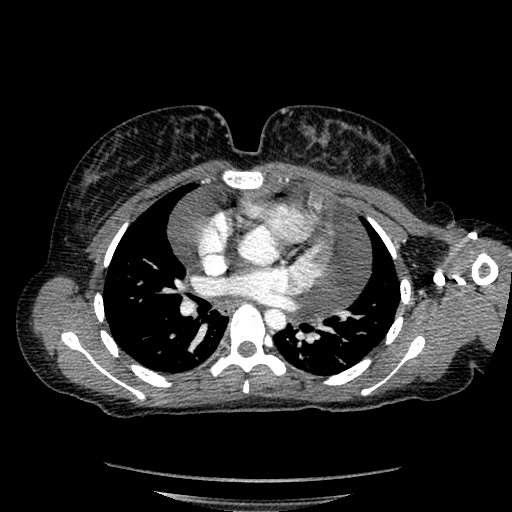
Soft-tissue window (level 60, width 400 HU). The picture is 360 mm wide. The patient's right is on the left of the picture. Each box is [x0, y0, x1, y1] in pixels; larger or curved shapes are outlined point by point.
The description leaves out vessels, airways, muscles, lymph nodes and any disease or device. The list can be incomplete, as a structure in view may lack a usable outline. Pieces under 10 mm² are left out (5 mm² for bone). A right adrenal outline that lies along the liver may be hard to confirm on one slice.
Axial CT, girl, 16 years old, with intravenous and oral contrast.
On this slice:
Right breast: outline 180,105 208,106 217,110 229,128 233,151 196,163 144,187 108,218 82,251 67,252 57,238 57,214 66,184 86,151 126,120 152,110
Right lung: outline 188,185 191,188 175,202 165,222 165,238 184,273 180,277 175,275 172,285 162,285 154,293 177,294 180,298 179,314 198,325 184,350 194,362 185,369 179,369 176,364 172,369 155,369 124,349 114,337 104,308 104,288 114,253 128,229 159,200 with a hole 143,257 159,269 154,270 141,259 with a hole 172,332 177,335 170,340 167,336; outline 199,299 204,300 209,305 209,308 206,312 208,315 212,311 215,311 221,317 227,320 217,344 213,350 202,359 198,355 198,347 206,338 208,330 210,328 210,324 207,320 200,317 198,312
Heart: outline 259,189 305,194 319,202 331,219 333,248 329,264 312,286 295,295 276,299 228,295 210,281 200,263 198,236 210,213 233,196
Esophagus: [220, 301, 235, 315]
Spinal canal: [237, 341, 255, 357]
Left breast: outline 294,105 350,110 390,130 409,148 419,164 424,184 421,207 412,209 393,193 378,187 312,167 264,158 259,150 264,124 278,109
Left lung: outline 368,226 383,242 397,272 400,299 393,321 381,342 346,369 327,376 304,371 280,354 273,337 291,326 300,341 311,343 326,328 324,321 327,318 337,316 344,320 350,314 348,308 371,273
Bones: outline 68,331 73,332 77,336 80,345 97,364 116,379 140,391 144,395 144,398 139,399 131,391 103,374 83,353 75,349 72,349 66,345 61,340 61,335 64,332; [93, 294, 103, 321]; outline 102,331 104,331 115,343 117,348 116,356 110,353 102,341 100,334; outline 125,223 127,224 127,226 115,246 109,263 105,266 103,262 106,251 115,235; outline 133,365 139,365 156,373 170,384 167,387 158,387 149,384 134,373 131,368; outline 245,305 254,308 259,316 264,327 264,336 268,335 271,339 271,345 262,344 263,352 266,355 275,356 284,364 285,371 282,374 276,375 265,364 256,364 247,372 236,364 230,364 217,375 212,373 211,368 219,359 225,358 230,354 232,344 229,324 234,314 with a hole 246,340 251,341 256,347 255,353 249,357 243,357 237,352 237,347; [223, 171, 262, 189]; [243, 381, 248, 393]; outline 366,359 370,361 368,366 353,379 339,385 330,385 325,383 332,376 337,375; outline 419,335 424,339 425,342 422,350 416,356 406,360 383,383 368,394 363,395 361,393 362,390 369,388 382,381 396,368 407,352 411,342; outline 369,217 379,225 390,239 396,251 395,257 392,256 384,241 368,220; outline 398,317 402,319 402,326 393,341 388,344 386,343 388,331; [400, 279, 410, 303]; [471, 253, 498, 286]
Skin surface: outline 302,104 342,108 378,122 411,151 421,169 425,191 432,200 446,205 462,218 487,222 510,234 510,296 491,354 470,382 460,391 441,399 410,399 360,411 299,409 115,417 41,381 27,363 18,343 16,310 24,287 46,259 62,193 85,152 106,132 134,116 181,105 202,105 214,109 225,120 234,142 249,150 258,143 272,114 287,106